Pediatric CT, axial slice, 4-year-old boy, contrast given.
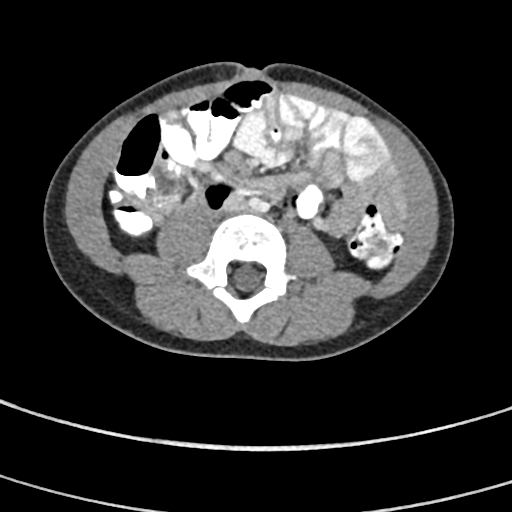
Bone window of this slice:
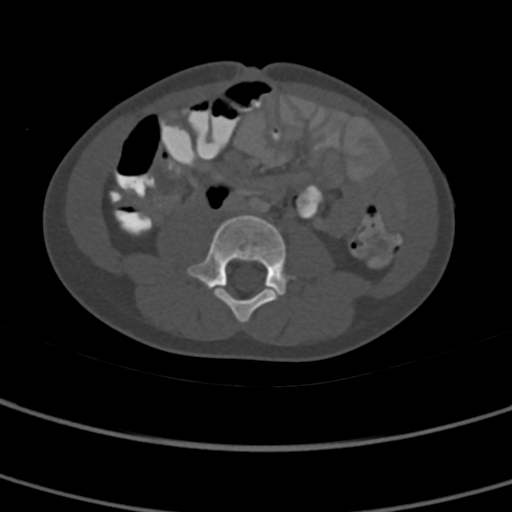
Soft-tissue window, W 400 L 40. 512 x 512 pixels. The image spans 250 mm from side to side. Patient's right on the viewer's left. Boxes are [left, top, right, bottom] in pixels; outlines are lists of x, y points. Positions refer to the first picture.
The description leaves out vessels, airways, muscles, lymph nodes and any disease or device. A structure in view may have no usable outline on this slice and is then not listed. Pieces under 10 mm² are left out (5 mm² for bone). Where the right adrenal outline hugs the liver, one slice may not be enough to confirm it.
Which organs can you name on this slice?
Large intestine, small intestine and duodenum.
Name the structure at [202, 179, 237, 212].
Duodenum.
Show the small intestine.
Outline 246,78 263,78 294,98 345,114 364,116 380,135 399,173 406,200 405,230 392,231 384,220 382,208 372,200 364,203 356,224 345,235 337,237 318,230 313,220 326,208 326,196 321,185 308,178 291,185 276,203 241,193 237,183 215,177 192,191 162,224 156,224 152,210 158,184 156,160 164,136 160,114 210,96.
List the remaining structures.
Large intestine: outline 152,112 159,117 162,134 153,163 155,188 150,207 153,227 146,234 131,238 121,230 111,214 108,187 122,140 140,117; [285, 181, 324, 218]; outline 368,202 372,202 378,206 383,223 392,234 402,234 404,237 399,254 381,269 371,269 363,259 353,255 347,247 348,238 359,223 364,207
Bones: outline 240,215 256,216 277,229 285,246 283,272 288,278 285,292 257,307 244,322 239,321 231,309 214,295 212,287 209,288 187,271 206,258 219,226 with a hole 235,258 256,260 267,269 264,283 266,287 246,300 233,298 223,288 226,284 225,267
Skin surface: outline 213,62 232,62 254,68 296,64 327,74 360,91 394,115 433,157 445,178 453,204 454,228 449,257 426,298 387,331 343,353 314,360 275,361 186,355 153,347 118,331 86,309 61,281 46,247 44,204 50,182 64,157 89,128 120,103 172,74